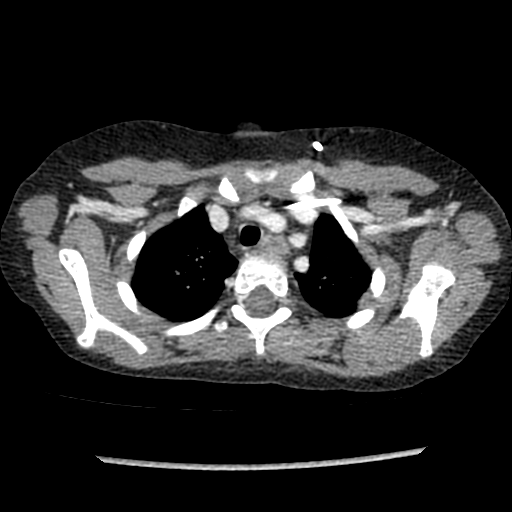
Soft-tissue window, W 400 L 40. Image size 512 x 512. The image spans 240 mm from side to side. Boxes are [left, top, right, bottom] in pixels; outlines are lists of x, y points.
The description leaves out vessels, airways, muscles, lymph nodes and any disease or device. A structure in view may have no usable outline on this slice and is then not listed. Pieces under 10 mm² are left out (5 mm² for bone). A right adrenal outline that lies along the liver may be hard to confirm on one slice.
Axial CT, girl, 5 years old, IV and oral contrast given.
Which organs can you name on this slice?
Right lung, spinal canal, esophagus and left lung.
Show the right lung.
Outline 198,207 203,209 207,224 221,238 236,263 223,279 217,298 207,309 191,319 172,319 151,309 136,295 133,286 136,267 142,249 156,233.
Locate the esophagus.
At [256, 236, 286, 253].
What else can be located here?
Spinal canal: [245, 287, 274, 315]
Left lung: outline 323,215 332,217 338,224 369,272 369,281 356,298 353,309 340,316 331,315 307,300 297,279 297,275 305,275 310,270 314,226
Skeleton: outline 63,249 76,251 84,261 88,274 91,297 96,311 109,322 136,337 146,348 143,353 139,353 119,334 100,326 95,330 90,345 84,346 80,344 78,337 85,330 86,315 77,291 76,283 60,261 59,254 60,250; [117, 282, 136, 312]; [127, 232, 145, 259]; outline 213,310 213,315 209,323 205,327 189,334 170,333 170,331 175,327 200,318; [178, 197, 196, 215]; [219, 177, 238, 201]; outline 240,304 242,305 242,308 245,311 246,315 252,319 269,318 281,307 285,307 290,311 290,314 287,318 271,327 265,333 262,343 262,353 258,353 256,350 256,339 254,337 250,337 253,334 252,332 243,322 237,319 233,314 231,309 232,306; [235, 258, 287, 296]; [246, 167, 271, 182]; [290, 171, 314, 193]; outline 330,208 337,208 337,210 345,218 345,220 356,233 356,240 351,238 347,234 343,226 332,213; [348, 309, 372, 328]; [371, 269, 384, 297]; outline 426,265 437,265 449,270 454,277 454,281 443,290 437,299 436,318 430,334 431,352 423,356 420,353 422,332 419,323 413,316 407,315 401,317 401,314 409,300 411,291 421,279 423,267
Outer skin contour: outline 239,119 250,119 278,129 372,126 393,130 451,158 483,185 510,218 510,298 458,363 412,387 379,393 314,391 268,384 120,375 91,367 65,353 37,316 1,279 1,218 23,181 58,147 99,128 125,121 155,120 218,130